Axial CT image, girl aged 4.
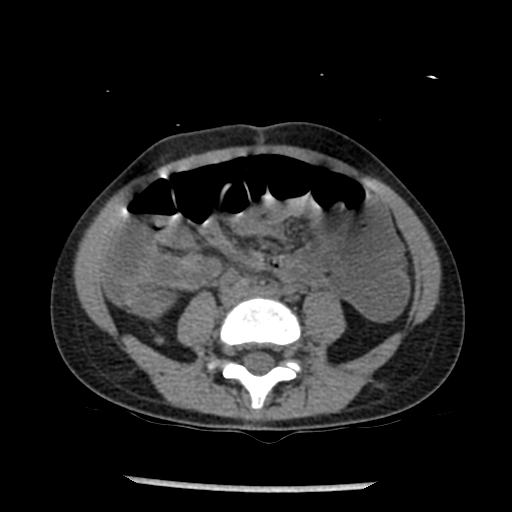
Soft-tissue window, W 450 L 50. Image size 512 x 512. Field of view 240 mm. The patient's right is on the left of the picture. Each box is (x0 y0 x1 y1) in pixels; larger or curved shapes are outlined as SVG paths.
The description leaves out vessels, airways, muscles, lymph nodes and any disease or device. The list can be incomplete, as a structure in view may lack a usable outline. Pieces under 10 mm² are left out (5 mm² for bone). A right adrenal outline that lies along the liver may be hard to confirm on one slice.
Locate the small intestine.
Outline M141 217L176 218L183 221L218 253L221 268L216 277L202 288L186 289L181 287L174 280L168 268L154 231Z; outline M256 153L284 154L346 172L366 182L378 194L401 238L409 271V301L397 318L377 322L363 316L350 302L331 291L333 283L318 265L293 252L314 234L307 220L288 217L287 236L282 239L243 238L226 227L220 218L226 190L231 183L241 181L247 175L250 156Z.
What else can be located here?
Large intestine: outline M242 155L247 159L245 173L226 184L212 217L238 246L299 258L317 268L327 278L329 287L313 289L303 282L283 281L266 272L246 269L208 242L198 232V226L185 217L131 213L152 233L158 255L175 287L176 297L169 308L154 317H143L113 304L102 287V261L108 240L126 213L131 197L171 172Z
Skeleton: outline M256 298L272 300L289 310L295 317L299 327V336L286 344L256 341L239 344L226 343L221 338V331L229 313L242 302Z; outline M288 362H293L298 366L299 369L294 371L295 376L291 379L277 381L265 395L261 406L257 408L252 406V398L250 392L242 382L238 378L225 377L223 374L225 366L230 363L243 366L252 375L262 376L276 367H287Z
Outer skin contour: outline M282 122L317 124L351 138L378 158L403 183L437 225L457 267L465 310L461 348L445 380L428 397L394 415L340 429L307 433L191 429L133 413L97 395L62 358L50 319V292L56 263L82 213L125 168L164 138L228 124Z